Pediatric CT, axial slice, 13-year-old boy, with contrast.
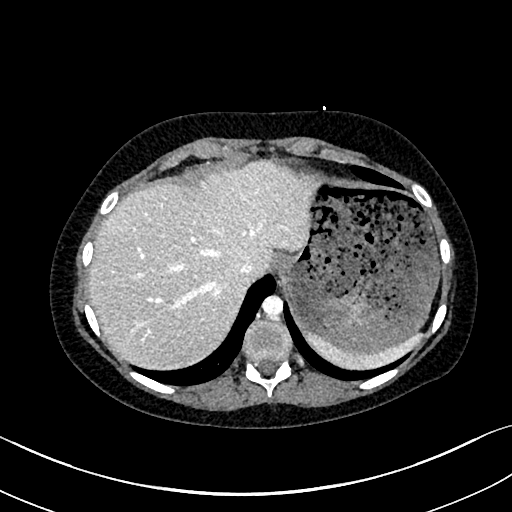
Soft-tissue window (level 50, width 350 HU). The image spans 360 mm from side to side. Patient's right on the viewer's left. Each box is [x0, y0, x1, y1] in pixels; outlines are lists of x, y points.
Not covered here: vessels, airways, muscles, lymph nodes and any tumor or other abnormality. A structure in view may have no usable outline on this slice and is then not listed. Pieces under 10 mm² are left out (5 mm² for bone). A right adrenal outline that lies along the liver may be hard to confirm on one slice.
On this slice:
- Spinal canal: [258, 359, 274, 375]
- Right lung: outline 267,274 274,278 276,289 261,303 245,332 240,352 220,376 196,385 175,386 152,379 139,371 139,369 173,370 184,368 210,354 228,333 248,288; 16.7 cm²
- Left lung: outline 286,311 288,311 293,323 299,331 301,337 305,341 305,343 322,360 336,368 346,370 348,372 367,372 377,370 379,371 369,376 361,377 359,379 341,379 339,377 335,377 318,369 300,352 296,346 292,338 292,334 288,328 288,324 285,317; outline 356,167 367,168 386,176 394,181 396,185 375,183 368,179 364,179 355,173 354,168; 7.2 cm²
- Esophagus: [270, 251, 288, 269]; 1.4 cm²
- Liver: outline 251,160 272,162 319,178 307,205 302,246 297,252 282,247 271,251 267,271 248,286 224,338 203,358 173,369 148,368 125,360 106,340 90,294 94,247 108,216 126,196 142,187 153,184 186,186 231,171; 154.0 cm²
- Spleen: outline 309,332 315,334 336,348 355,355 367,355 385,350 406,341 417,333 420,333 421,337 406,353 384,365 369,369 349,369 336,365 317,351 307,338; 8.4 cm²
- Stomach: outline 321,182 406,192 426,211 437,247 439,278 423,323 404,340 376,351 355,353 308,329 299,320 285,285 285,275 307,242 310,200; 101.3 cm²
- Bones: [82, 242, 92, 264]; outline 86,306 89,306 94,313 98,324 99,334 97,334 92,329 88,322 84,309; outline 113,193 117,194 117,200 114,206 108,212 102,213 100,210 102,204 106,198; outline 132,372 140,374 142,376 167,386 171,388 173,391 170,393 165,393 152,389 136,380 131,375; outline 284,362 287,362 290,368 290,374 286,378 279,381 273,387 270,395 268,395 268,391 263,385 255,381 252,381 246,376 246,369 248,364 250,364 257,371 262,379 272,379; outline 391,370 396,370 395,374 383,383 370,388 361,387 361,385 364,382; outline 414,186 419,186 423,189 429,197 431,203 430,205 428,206 423,204 416,197 413,190; [432, 305, 445, 331]; [440, 240, 449, 262]
- Skin surface: outline 303,110 350,112 389,126 420,151 447,186 469,230 477,266 475,315 469,338 457,362 441,377 372,409 321,423 278,429 234,429 172,421 134,409 105,393 66,355 58,339 50,307 50,272 56,245 87,187 125,143 145,129 170,118 200,112